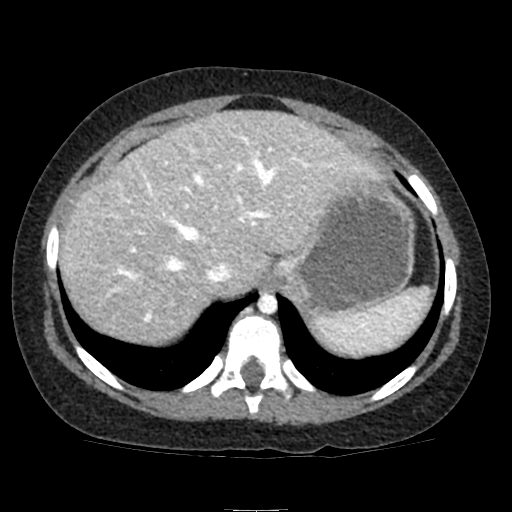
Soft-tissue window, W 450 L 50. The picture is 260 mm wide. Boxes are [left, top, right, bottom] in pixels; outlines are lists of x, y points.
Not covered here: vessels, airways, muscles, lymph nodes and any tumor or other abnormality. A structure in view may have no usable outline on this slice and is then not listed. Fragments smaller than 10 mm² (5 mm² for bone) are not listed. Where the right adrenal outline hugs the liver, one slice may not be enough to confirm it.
Axial CT, boy aged 4, with intravenous contrast.
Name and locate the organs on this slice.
[{"structure": "liver", "location": ["outline 231,110 276,111 302,118 337,138 389,181 383,184 353,177 336,184 321,201 307,232 295,247 272,254 260,277 246,291 210,301 176,338 162,344 141,344 99,331 75,308 60,272 60,247 76,202 84,192 100,184 124,157 146,142 193,120"]},
{"structure": "right lung", "location": ["outline 248,297 252,299 229,322 223,342 211,362 198,375 172,389 149,389 135,385 109,369 78,340 63,302 66,298 77,317 100,336 141,348 164,350 187,342 202,328 206,318 223,304"]},
{"structure": "vertebral canal", "location": ["[241, 361, 263, 384]"]},
{"structure": "stomach", "location": ["outline 349,180 365,180 382,186 408,208 413,219 411,270 400,289 365,307 344,312 313,313 303,303 297,285 288,276 274,275 272,268 276,262 289,258 299,249 327,195"]},
{"structure": "left lung", "location": ["outline 440,287 441,305 427,342 410,363 372,389 347,394 322,389 294,364 288,354 278,313 279,298 284,298 295,309 307,333 319,348 334,358 358,362 391,354 405,346 428,318"]},
{"structure": "spleen", "location": ["outline 420,285 427,286 431,291 425,314 404,341 385,351 369,355 341,353 321,339 312,323 314,316 363,310"]},
{"structure": "bone", "location": ["[46, 227, 58, 268]", "outline 79,347 102,365 114,377 121,388 114,387 98,377 83,362 79,356 77,351 77,348", "outline 217,356 221,359 222,366 216,375 205,385 192,391 185,392 183,389 208,368", "outline 247,316 261,317 275,326 279,337 280,372 286,387 284,390 274,387 262,388 260,384 265,376 265,368 259,359 252,354 240,367 239,372 244,386 242,388 229,387 215,396 211,390 224,372 230,334 234,326", "[245, 395, 261, 412]", "outline 287,360 290,361 293,367 307,381 312,387 312,390 306,390 298,387 290,379 282,367 284,362", "outline 411,367 415,369 410,378 403,385 382,398 372,398 388,382 404,370", "outline 412,175 417,176 428,189 436,205 435,213 433,213 427,207 410,183 408,178", "[444, 259, 456, 312]"]},
{"structure": "body surface (skin)", "location": ["outline 202,66 304,71 353,84 405,113 440,153 465,199 482,243 489,275 490,314 483,351 469,384 451,410 427,430 378,449 329,449 309,455 274,451 156,449 106,441 79,431 52,409 38,389 20,351 12,315 14,247 24,210 36,183 69,134 104,101 148,78"]}]